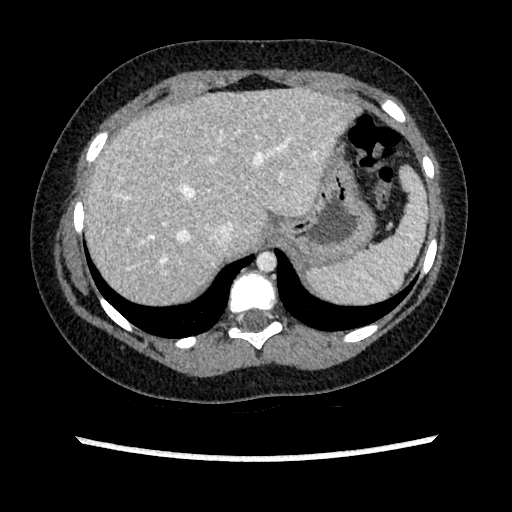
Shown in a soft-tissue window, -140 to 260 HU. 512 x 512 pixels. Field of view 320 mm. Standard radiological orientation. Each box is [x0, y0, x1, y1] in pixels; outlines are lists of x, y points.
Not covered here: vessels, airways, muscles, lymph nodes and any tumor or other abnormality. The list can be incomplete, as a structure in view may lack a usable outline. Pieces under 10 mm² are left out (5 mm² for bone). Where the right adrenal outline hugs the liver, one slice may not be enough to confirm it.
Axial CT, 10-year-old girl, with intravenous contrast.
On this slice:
[{"structure": "vertebral canal", "location": ["outline 251,308 259,309 263,312 266,317 265,326 257,331 248,330 244,328 240,323 240,318 243,313"]},
{"structure": "right lung", "location": ["outline 248,257 250,261 235,274 229,284 227,301 217,320 204,331 190,333 184,337 163,337 135,325 102,294 90,267 91,264 93,265 101,279 129,303 149,308 170,308 195,302 211,288 218,275 227,266"], "area": "area 15.4 cm²"},
{"structure": "left lung", "location": ["outline 277,251 285,255 299,283 307,293 334,306 347,308 372,306 389,300 404,290 407,291 392,309 370,323 348,329 319,329 301,321 284,306 278,291"], "area": "area 12.9 cm²"},
{"structure": "esophagus", "location": ["outline 273,215 278,216 283,222 282,234 276,243 266,245 263,242 266,238 270,227 270,216"], "area": "area 1.6 cm²"},
{"structure": "liver", "location": ["outline 282,88 318,90 362,108 335,141 310,209 294,218 270,211 268,228 261,244 245,255 226,261 209,283 186,301 161,306 142,305 118,292 97,268 84,231 88,181 109,139 128,122 190,98 210,93"], "area": "area 154.4 cm²"},
{"structure": "spleen", "location": ["outline 402,164 413,167 423,183 428,200 428,223 421,249 400,288 389,297 361,304 336,303 319,296 308,285 306,270 347,260 376,245 396,229 404,204 408,201 408,193 402,188 399,178"], "area": "area 26.4 cm²"},
{"structure": "stomach", "location": ["outline 332,154 340,156 349,164 364,202 375,214 376,227 369,242 358,253 335,263 305,267 297,248 282,239 284,219 298,219 311,210"], "area": "area 23.4 cm²"},
{"structure": "large bowel", "location": ["outline 365,112 369,112 377,123 397,130 403,138 398,153 391,159 395,178 389,204 382,212 377,211 372,205 368,193 367,176 354,162 354,151 346,137 346,132 353,121"], "area": "area 13.0 cm²"},
{"structure": "bone", "location": ["outline 78,202 81,203 83,209 83,226 80,231 76,230 73,223 73,212", "outline 102,133 105,133 107,135 105,143 96,157 90,161 86,158 90,144 98,135", "outline 102,299 106,301 127,321 131,328 129,330 116,323 106,313 101,303", "[176, 337, 195, 348]", "outline 273,322 278,322 281,325 281,329 277,333 267,338 259,348 257,348 243,338 230,337 228,333 232,328 237,328 241,332 257,333 265,329", "outline 249,274 259,275 270,283 274,296 272,304 268,309 250,307 242,311 233,311 230,305 232,288 237,280 242,276 246,276", "outline 371,325 376,326 376,329 367,337 355,342 345,341 346,335 350,332", "outline 387,100 393,102 402,111 405,117 403,121 398,121 395,119 382,107", "[422, 156, 434, 177]", "outline 432,240 435,241 436,251 430,268 425,272 423,270 423,262 427,249"]},
{"structure": "body surface (skin)", "location": ["outline 293,38 332,40 371,50 407,72 435,109 459,156 467,192 463,250 447,301 433,327 407,355 384,371 341,389 316,395 286,395 211,404 166,401 132,392 99,373 71,347 53,322 38,291 30,254 30,226 36,191 48,158 66,124 90,92 116,68 144,52 194,40"]}]